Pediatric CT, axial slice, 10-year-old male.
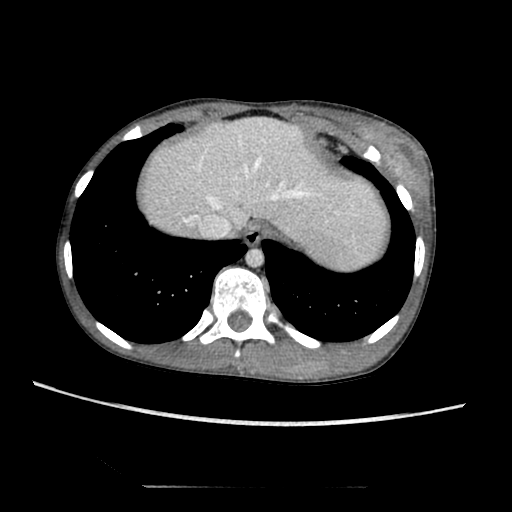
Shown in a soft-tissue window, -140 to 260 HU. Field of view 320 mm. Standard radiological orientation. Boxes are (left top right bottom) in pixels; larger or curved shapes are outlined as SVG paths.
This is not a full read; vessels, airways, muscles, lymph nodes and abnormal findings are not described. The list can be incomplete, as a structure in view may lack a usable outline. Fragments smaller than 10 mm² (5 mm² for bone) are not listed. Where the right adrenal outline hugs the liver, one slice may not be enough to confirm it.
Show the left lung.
Outline M349 159L369 163L387 181L405 209L415 237L413 272L401 306L386 321L355 339L329 341L301 331L275 303L266 275V255L262 245L266 240L275 242L334 274H356L381 262L392 240L390 210L378 186L347 165Z; about 44.3 cm² on this slice.
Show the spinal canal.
At (226 309 252 330).
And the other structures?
Right lung: outline M169 124L181 129L160 139L137 173L133 189L137 211L148 228L164 236L204 242L236 240L246 249L239 258L217 270L211 282L209 300L190 329L174 339L143 343L119 335L99 321L86 306L74 278L70 230L76 205L105 158L119 144L143 138Z; about 73.2 cm² on this slice
Liver: outline M248 117L274 118L297 124L305 144L327 170L336 176L359 177L367 182L386 217L383 247L373 261L358 268L342 269L344 254L334 239L320 236L301 244L274 223L258 217H248L240 234L227 239L176 235L148 220L141 209L139 195L150 158L160 149L203 126Z; about 89.7 cm² on this slice
Esophagus: (243 220 269 246); about 2.0 cm² on this slice
Spleen: (308 239 342 267); about 2.8 cm² on this slice
Skeleton: (64 242 71 276); (75 171 92 196); outline M97 323L103 325L123 339L130 346L129 348L122 347L106 337L98 329L96 325Z; (124 126 141 139); outline M205 310L211 314V322L192 339H183L184 336L200 321Z; outline M231 268L247 270L262 283L266 304L262 321L272 336L273 342L259 338L236 340L230 337H219L208 343H203L200 340L218 320L213 309L216 280L221 273Z with a hole M238 307L245 309L252 317V323L242 332H235L227 322L229 314Z; (268 314 277 321); outline M286 326L312 338L317 341L319 345L315 348L306 347L296 341L290 335L285 328Z; (364 146 380 161); outline M395 316H397L398 319L387 333L374 342L371 343L368 341L370 336L377 329Z; (396 185 412 209); (414 238 424 275)
Outer skin contour: outline M194 98L246 102L319 100L344 104L397 124L424 149L431 164L435 191L433 263L419 312L409 333L380 367L357 379L323 385H283L171 373L116 357L99 346L76 320L64 296L57 268L58 239L74 183L94 157L129 123L161 107Z